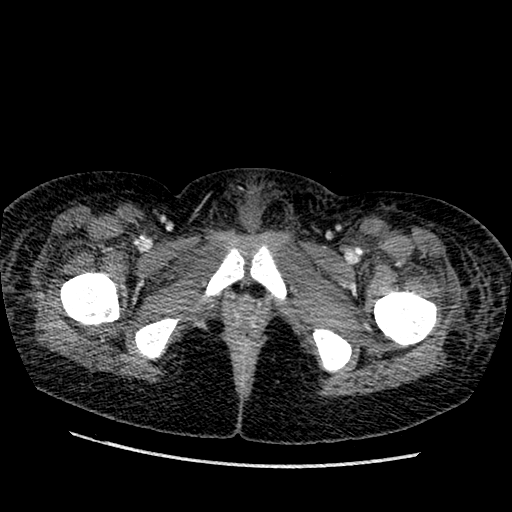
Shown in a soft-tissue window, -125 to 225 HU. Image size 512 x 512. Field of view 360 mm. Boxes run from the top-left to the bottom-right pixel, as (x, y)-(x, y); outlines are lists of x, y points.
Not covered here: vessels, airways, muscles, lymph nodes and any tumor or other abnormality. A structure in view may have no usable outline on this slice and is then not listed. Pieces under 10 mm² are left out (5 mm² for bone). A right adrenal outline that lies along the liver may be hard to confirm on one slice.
Axial CT image, female aged 12, with intravenous contrast.
Structures:
Rectum: (226, 319)-(261, 352)
Right proximal femur: (60, 273)-(118, 324)
Left proximal femur: outline (392, 292) (413, 294) (432, 303) (435, 309) (433, 324) (426, 335) (419, 341) (410, 344) (400, 344) (392, 341) (382, 333) (374, 315) (374, 306) (378, 300)
Other bones: (135, 319)-(176, 357); outline (233, 249) (237, 250) (243, 259) (243, 275) (222, 288) (217, 293) (212, 295) (208, 294) (206, 292) (209, 281) (217, 272) (224, 260); outline (262, 247) (264, 247) (267, 250) (285, 286) (286, 293) (282, 298) (279, 298) (272, 293) (266, 286) (254, 278) (251, 274) (250, 271) (253, 265) (252, 261) (254, 259) (254, 256); (313, 329)-(351, 370)
Outer skin contour: outline (248, 167) (293, 172) (345, 195) (387, 190) (437, 198) (467, 212) (491, 232) (510, 253) (510, 296) (489, 359) (462, 403) (424, 423) (389, 435) (323, 445) (277, 445) (238, 437) (185, 437) (125, 425) (55, 399) (37, 386) (18, 349) (1, 296) (1, 217) (5, 209) (35, 186) (80, 172) (131, 172) (179, 190) (205, 174)